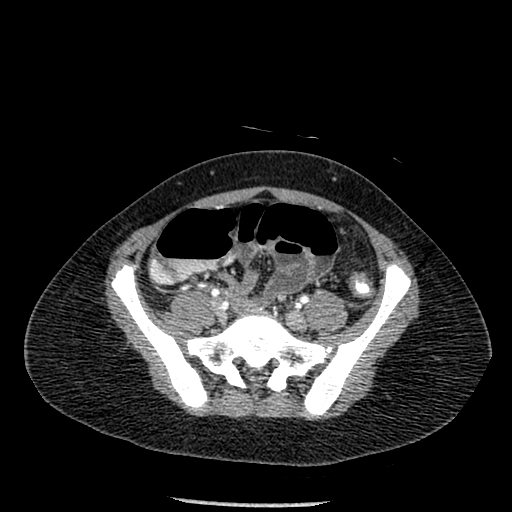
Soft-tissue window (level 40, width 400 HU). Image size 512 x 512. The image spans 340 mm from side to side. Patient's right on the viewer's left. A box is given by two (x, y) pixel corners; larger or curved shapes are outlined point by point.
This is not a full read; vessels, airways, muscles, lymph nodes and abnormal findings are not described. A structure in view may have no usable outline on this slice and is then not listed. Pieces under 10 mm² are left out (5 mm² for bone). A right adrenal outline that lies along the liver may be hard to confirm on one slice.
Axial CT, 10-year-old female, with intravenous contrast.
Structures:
[{"structure": "small bowel", "location": ["outline (250, 201) (284, 201) (325, 212) (339, 227) (340, 254) (324, 276) (306, 287) (279, 296) (265, 307) (236, 311) (228, 298) (227, 283) (215, 276) (224, 270) (242, 280) (237, 230) (242, 209)"]},
{"structure": "large bowel", "location": ["outline (235, 205) (240, 207) (240, 211) (234, 234) (238, 256) (233, 261) (223, 267) (166, 285) (156, 285) (151, 281) (150, 250) (160, 228) (171, 217) (189, 207)", "(349, 272)-(371, 298)"]},
{"structure": "bone", "location": ["outline (124, 266) (129, 266) (133, 270) (135, 290) (147, 317) (154, 325) (174, 339) (184, 359) (198, 375) (206, 393) (206, 400) (202, 405) (193, 407) (182, 400) (172, 385) (167, 368) (161, 358) (113, 288) (112, 282)", "outline (250, 315) (271, 318) (297, 340) (318, 344) (324, 349) (330, 347) (331, 350) (322, 362) (315, 363) (302, 375) (289, 375) (285, 387) (278, 391) (268, 385) (270, 377) (280, 364) (274, 357) (259, 367) (250, 365) (241, 356) (234, 357) (231, 362) (244, 384) (244, 387) (240, 387) (231, 384) (223, 374) (213, 372) (199, 356) (189, 352) (188, 340) (216, 336) (240, 318)", "outline (393, 265) (397, 266) (409, 279) (410, 284) (407, 290) (356, 360) (337, 397) (323, 413) (310, 413) (304, 401) (314, 381) (332, 360) (338, 347) (359, 337) (373, 321) (382, 301) (386, 271) (388, 267)"]},
{"structure": "body surface (skin)", "location": ["outline (253, 150) (308, 152) (355, 170) (392, 199) (432, 239) (460, 274) (481, 312) (491, 349) (485, 368) (467, 399) (455, 415) (435, 432) (396, 449) (319, 467) (221, 461) (152, 451) (106, 435) (64, 415) (38, 390) (24, 359) (26, 327) (42, 292) (73, 253) (105, 222) (170, 176) (211, 158)"]}]